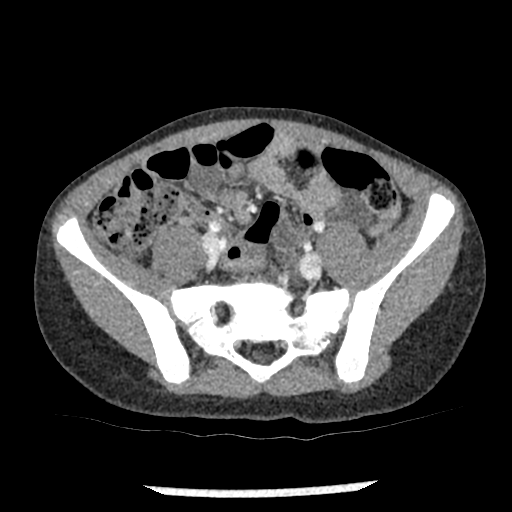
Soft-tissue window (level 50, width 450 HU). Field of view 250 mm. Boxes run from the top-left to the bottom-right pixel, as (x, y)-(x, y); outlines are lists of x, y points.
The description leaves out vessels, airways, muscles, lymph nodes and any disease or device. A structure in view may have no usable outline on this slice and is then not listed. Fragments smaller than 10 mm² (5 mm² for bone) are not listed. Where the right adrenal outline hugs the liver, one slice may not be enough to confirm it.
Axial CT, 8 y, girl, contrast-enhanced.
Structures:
The large intestine is at outline (134, 166) (175, 186) (181, 192) (183, 203) (178, 217) (158, 229) (145, 252) (137, 257) (128, 257) (103, 246) (93, 233) (91, 220) (98, 201); outline (266, 199) (273, 199) (278, 202) (280, 218) (271, 233) (268, 244) (268, 262) (265, 270) (253, 275) (233, 274) (223, 270) (219, 266) (219, 259) (225, 251) (228, 242) (235, 234) (248, 227) (256, 219) (260, 206); outline (326, 146) (367, 153) (386, 169) (397, 184) (402, 207) (401, 218) (390, 229) (375, 237) (371, 238) (366, 235) (365, 228) (372, 226) (377, 216) (368, 207) (361, 191) (341, 188) (324, 169) (320, 156). Small intestine at outline (259, 122) (319, 140) (323, 145) (318, 159) (327, 176) (340, 190) (359, 193) (375, 217) (374, 222) (365, 227) (341, 218) (315, 219) (311, 226) (316, 238) (314, 241) (307, 239) (302, 245) (298, 262) (300, 277) (296, 280) (289, 277) (272, 251) (273, 233) (284, 213) (288, 214) (294, 226) (302, 223) (298, 203) (293, 198) (272, 191) (257, 180) (244, 178) (225, 186) (234, 191) (231, 203) (225, 205) (201, 196) (184, 178) (170, 181) (142, 164) (156, 151) (220, 138); outline (182, 191) (198, 198) (209, 210) (221, 216) (236, 228) (237, 232) (234, 234) (222, 234) (220, 232) (223, 227) (222, 223) (215, 219) (212, 219) (206, 224) (185, 219) (182, 215) (185, 204) (184, 195). Bones at outline (73, 217) (77, 220) (80, 231) (95, 258) (112, 275) (132, 289) (156, 299) (167, 309) (188, 358) (186, 379) (179, 383) (165, 379) (157, 364) (149, 334) (134, 305) (106, 277) (68, 251) (57, 240) (56, 235) (60, 226); outline (256, 282) (271, 284) (289, 295) (291, 300) (285, 310) (293, 319) (304, 314) (307, 297) (343, 288) (349, 294) (349, 305) (338, 322) (338, 329) (321, 339) (329, 341) (325, 347) (316, 354) (296, 356) (263, 381) (254, 379) (231, 360) (208, 353) (188, 330) (194, 323) (181, 320) (174, 313) (170, 299) (173, 290) (201, 286) (229, 290) (237, 284) with a hole (219, 300) (230, 304) (235, 312) (232, 320) (221, 328) (213, 323) (212, 307) with a hole (248, 338) (255, 341) (282, 339) (287, 342) (288, 349) (269, 366) (253, 364) (233, 348) (236, 340); outline (433, 193) (448, 199) (453, 204) (454, 212) (438, 236) (394, 278) (385, 291) (374, 320) (364, 374) (357, 381) (346, 382) (338, 375) (336, 357) (346, 334) (347, 319) (354, 298) (359, 291) (367, 289) (381, 279) (411, 248) (420, 232). Skin surface: outline (222, 107) (290, 108) (329, 116) (433, 169) (449, 180) (463, 196) (483, 245) (483, 297) (457, 359) (440, 381) (414, 403) (380, 415) (328, 424) (288, 419) (158, 417) (129, 411) (97, 397) (63, 368) (48, 347) (36, 315) (34, 266) (42, 223) (54, 200) (84, 172) (158, 128) (190, 114).